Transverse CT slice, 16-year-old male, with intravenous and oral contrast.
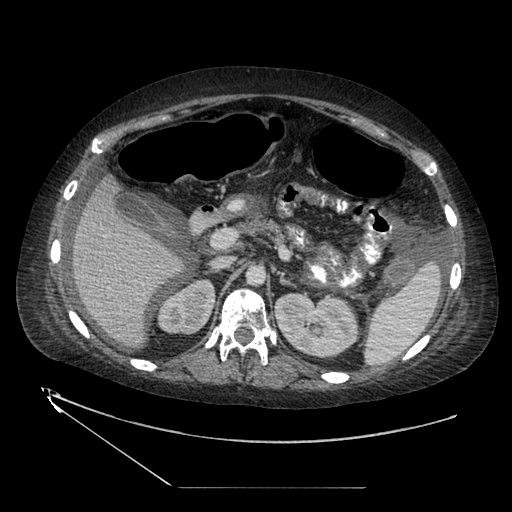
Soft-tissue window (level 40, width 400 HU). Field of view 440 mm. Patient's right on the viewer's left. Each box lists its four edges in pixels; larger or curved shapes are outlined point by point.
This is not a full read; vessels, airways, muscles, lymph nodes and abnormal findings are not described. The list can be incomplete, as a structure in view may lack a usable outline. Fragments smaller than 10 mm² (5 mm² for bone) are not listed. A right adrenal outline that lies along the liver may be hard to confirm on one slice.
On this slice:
[{"structure": "liver", "location": ["outline (107, 174) (111, 174) (121, 186) (111, 200) (117, 217) (156, 239) (183, 265) (181, 273) (164, 282) (149, 297) (144, 308) (147, 344) (141, 349) (129, 349) (109, 336) (83, 304) (74, 282) (71, 263) (74, 235) (90, 195)"]},
{"structure": "gallbladder", "location": ["outline (126, 191) (133, 192) (143, 199) (177, 233) (178, 236) (175, 238) (160, 234) (121, 217) (114, 207) (114, 200) (120, 193)"]},
{"structure": "large intestine", "location": ["outline (234, 111) (278, 114) (287, 127) (282, 142) (251, 167) (212, 182) (187, 180) (150, 184) (124, 177) (116, 166) (118, 149) (143, 132) (176, 121) (211, 119)", "outline (333, 119) (404, 156) (409, 170) (399, 192) (380, 199) (352, 197) (334, 188) (314, 170) (310, 160) (312, 137) (322, 124)", "outline (399, 257) (406, 257) (412, 260) (414, 262) (413, 271) (410, 276) (401, 283) (394, 285) (386, 284) (382, 280) (382, 272) (392, 260)"]},
{"structure": "right kidney", "location": ["outline (203, 279) (209, 280) (214, 287) (213, 307) (206, 322) (193, 333) (186, 335) (182, 333) (170, 334) (162, 330) (157, 319) (162, 303) (172, 294)"]},
{"structure": "duodenum", "location": ["outline (206, 203) (216, 207) (217, 214) (223, 219) (223, 221) (215, 223) (195, 235) (191, 231) (189, 226) (190, 216) (198, 206)"]},
{"structure": "stomach", "location": ["outline (242, 193) (254, 194) (258, 198) (256, 203) (248, 211) (239, 216) (232, 218) (224, 217) (219, 210) (221, 203) (229, 196)"]},
{"structure": "spinal canal", "location": ["outline (240, 327) (247, 327) (253, 331) (254, 336) (250, 342) (241, 344) (234, 338) (234, 331)"]},
{"structure": "pancreas", "location": ["outline (257, 216) (269, 216) (277, 220) (283, 229) (284, 236) (280, 237) (262, 229) (250, 228) (237, 224) (242, 219)"]},
{"structure": "left kidney", "location": ["outline (289, 293) (303, 294) (314, 304) (328, 297) (345, 302) (356, 321) (357, 335) (354, 342) (329, 356) (306, 353) (293, 346) (282, 333) (274, 311) (277, 299)"]},
{"structure": "small intestine", "location": ["outline (291, 181) (351, 201) (390, 205) (394, 226) (389, 242) (357, 287) (325, 289) (309, 285) (303, 279) (303, 258) (290, 243) (286, 227) (276, 211) (280, 191)"]},
{"structure": "spleen", "location": ["outline (431, 261) (437, 266) (440, 283) (435, 307) (428, 322) (417, 337) (396, 356) (380, 364) (367, 364) (364, 357) (365, 346) (371, 319) (377, 307) (399, 292) (426, 263)"]},
{"structure": "bones", "location": ["outline (55, 240) (57, 240) (60, 244) (60, 258) (58, 261) (54, 263) (50, 257) (50, 250) (52, 243)", "outline (73, 180) (77, 182) (76, 189) (73, 195) (69, 199) (66, 199) (63, 196) (64, 190) (68, 184)", "outline (70, 311) (74, 312) (82, 321) (87, 328) (89, 337) (86, 337) (82, 334) (72, 323) (69, 316)", "left=91, top=138, right=102, bottom=153", "outline (132, 359) (146, 360) (154, 364) (155, 367) (151, 371) (146, 369) (139, 369) (131, 363) (130, 361)", "outline (241, 289) (246, 289) (260, 296) (264, 304) (267, 324) (276, 334) (275, 343) (272, 343) (268, 335) (263, 338) (267, 349) (267, 363) (265, 364) (262, 364) (261, 357) (255, 348) (247, 348) (242, 353) (237, 346) (228, 351) (223, 361) (220, 356) (219, 345) (222, 340) (221, 333) (217, 336) (212, 346) (207, 348) (205, 346) (213, 330) (221, 323) (222, 307) (226, 298) (235, 290) with a hole (246, 325) (252, 327) (254, 338) (250, 343) (242, 346) (234, 339) (233, 333) (238, 327)", "outline (328, 372) (341, 372) (346, 374) (348, 378) (340, 383) (331, 383) (322, 377) (322, 374)", "outline (426, 335) (429, 336) (427, 343) (417, 353) (405, 360) (403, 359) (402, 358) (407, 351) (416, 342)", "left=424, top=162, right=436, bottom=175", "outline (446, 205) (448, 205) (452, 209) (456, 216) (456, 224) (454, 226) (450, 225) (447, 220) (444, 210) (444, 207)", "outline (456, 263) (459, 265) (461, 277) (458, 285) (455, 288) (453, 288) (450, 285) (449, 280) (452, 266)"]},
{"structure": "skin surface", "location": ["outline (216, 66) (293, 68) (357, 82) (400, 104) (439, 141) (457, 166) (481, 213) (497, 277) (495, 328) (484, 350) (465, 370) (436, 385) (375, 401) (326, 409) (268, 409) (156, 397) (55, 361) (30, 342) (16, 305) (16, 272) (32, 205) (60, 154) (84, 125) (123, 96) (169, 76)"]}]